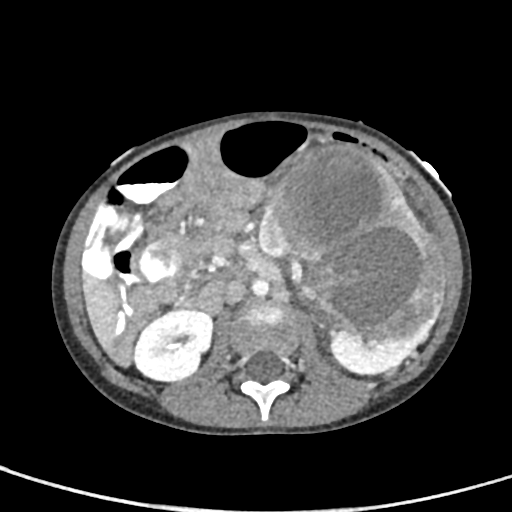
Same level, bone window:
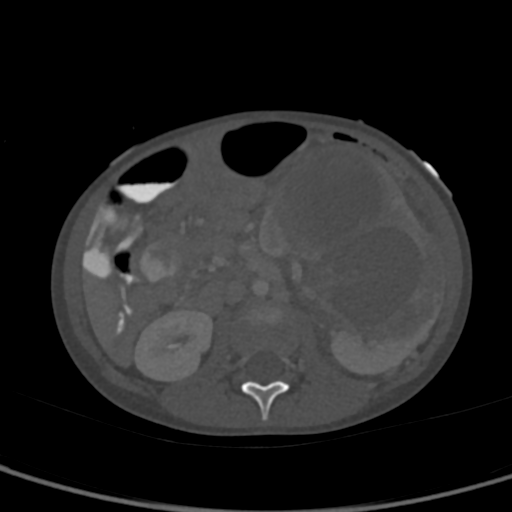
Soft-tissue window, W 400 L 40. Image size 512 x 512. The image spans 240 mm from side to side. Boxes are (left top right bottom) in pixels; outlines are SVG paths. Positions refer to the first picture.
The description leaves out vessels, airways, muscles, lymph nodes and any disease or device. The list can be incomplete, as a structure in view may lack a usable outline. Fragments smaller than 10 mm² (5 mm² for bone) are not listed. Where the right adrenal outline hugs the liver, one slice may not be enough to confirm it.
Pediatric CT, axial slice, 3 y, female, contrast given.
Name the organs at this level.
Liver, small intestine, large intestine, right kidney, spinal canal and left kidney.
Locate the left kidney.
Outline M324 146H351L381 164L397 182L418 224L424 231L438 237L444 253L446 286L433 325L402 361L376 375L351 371L334 356L330 342L336 322L321 308L316 291L307 283L310 264L294 255L277 259L263 252L259 246L262 212L276 180L300 156Z.
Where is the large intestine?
Outline M173 144L183 146L190 153L188 167L180 183L161 194L150 204L131 203L119 207L116 210L117 221L113 224H103L100 218V207L118 174L144 156Z; outline M125 249L131 250L133 267L145 281L142 283L134 284L129 289L127 294V302L132 307L133 311L126 321L123 333L117 337L116 328L118 315L120 312V301L116 288L107 280L113 273L111 261L112 256L115 253Z; outline M256 120H286L320 128H337L390 156L407 170L408 176L405 180L398 179L389 168L363 149L351 144L335 143L327 137L317 135L309 136L264 177L241 176L222 162L220 137L229 128Z.
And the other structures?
Liver: (82 271 118 350)
Small intestine: outline M218 132L217 154L221 164L241 178L263 180L266 183L263 200L249 212V221L235 236L237 254L234 257L213 254L200 260L188 272L178 298L171 304L162 303L161 312L139 329L132 347V363L123 368L107 352L112 349L115 339L125 333L135 311L129 300L130 291L144 284L146 279L136 269L134 251L130 247L110 255L111 273L106 279H100L82 267V251L94 214L97 209L102 226H115L120 219L118 211L126 207L137 208L148 222L168 221L178 209L156 203L161 196L177 188L188 173L192 153L183 143Z with a hole M202 203L207 207L209 216L205 230L194 237L177 234L173 228L184 213Z; outline M214 279L224 280L222 291V308L217 315H213L194 307H180L183 300L189 294L201 290L208 282Z
Right kidney: outline M173 309H191L208 314L213 324L212 342L209 350L201 356L200 365L192 375L178 381H157L145 376L136 368L134 348L141 330L160 315Z
Spinal canal: (246 351 284 383)
Bones: outline M276 380H281L285 382L289 385V387L287 390L282 393H279L273 399L267 413V419L263 420L260 406L253 397L242 391L241 385L244 382L253 381L264 386Z; (265 310 279 321)
Skin surface: outline M258 112L321 114L364 124L424 160L449 191L465 230L471 260L467 313L451 352L437 372L408 399L374 417L330 431L291 435H210L184 431L151 421L117 405L78 368L66 348L54 313V252L74 205L127 152L191 124Z